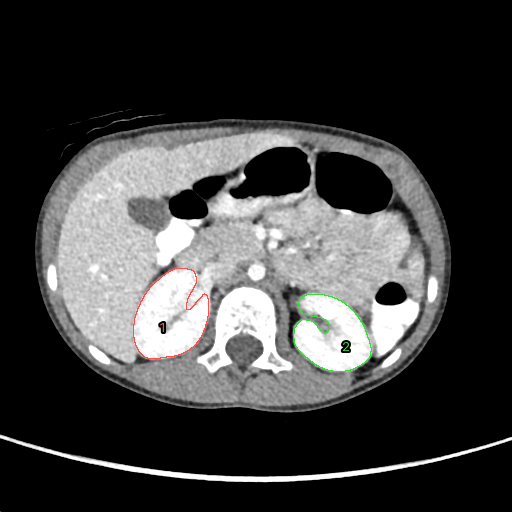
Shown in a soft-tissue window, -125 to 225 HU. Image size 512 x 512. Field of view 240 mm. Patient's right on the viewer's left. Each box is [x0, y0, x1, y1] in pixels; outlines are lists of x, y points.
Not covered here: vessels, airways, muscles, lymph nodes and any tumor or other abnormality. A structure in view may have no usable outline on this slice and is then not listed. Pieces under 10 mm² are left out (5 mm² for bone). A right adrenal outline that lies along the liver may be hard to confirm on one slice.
Transverse CT slice, girl, 4 years old, contrast given.
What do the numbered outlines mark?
1: right kidney
2: left kidney
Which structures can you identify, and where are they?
- Liver: outline 248,133 272,134 289,141 264,147 227,171 203,175 164,199 146,194 129,195 125,199 125,216 151,235 155,256 154,272 135,305 132,317 135,359 123,361 91,342 79,330 66,307 58,274 61,230 79,190 101,167 128,151 145,146 173,150 199,141; about 40.6 cm² on this slice
- Gallbladder: [125, 196, 170, 230]; about 2.6 cm² on this slice
- Right kidney: outline 174,268 191,269 196,276 196,283 187,299 187,309 202,294 207,295 208,316 205,328 199,340 189,350 174,356 147,358 138,351 134,342 134,317 149,287; about 11.1 cm² on this slice
- Large intestine: outline 214,175 224,176 225,182 209,200 209,220 196,232 193,240 157,274 158,261 155,238 159,232 165,230 172,223 168,199 196,181; outline 318,149 348,152 378,162 394,184 394,196 390,205 375,215 353,215 323,203 314,191 314,152; outline 388,280 401,282 405,286 407,293 417,300 419,308 414,321 404,334 386,353 377,357 373,353 368,324 374,292 382,283; about 22.1 cm² on this slice
- Duodenum: outline 216,226 218,228 215,236 215,255 209,262 198,269 195,269 190,266 179,266 175,263 176,258 195,243 200,233; [272, 253, 316, 288]; about 4.7 cm² on this slice
- Stomach: outline 286,144 300,145 311,154 312,184 309,193 295,203 271,206 247,220 214,220 211,216 212,200 238,175 240,166 259,152; about 11.5 cm² on this slice
- Pancreas: [217, 227, 260, 262]; about 2.8 cm² on this slice
- Spinal canal: [230, 337, 258, 363]
- Small intestine: outline 310,194 322,205 344,215 367,218 389,211 399,212 409,236 422,250 424,288 421,297 415,298 402,280 385,279 374,287 369,310 362,315 340,297 314,291 318,268 310,254 322,241 322,233 308,232 293,237 264,222 264,216 270,209 299,204; about 21.4 cm² on this slice
- Left kidney: outline 306,294 332,296 355,312 365,328 371,347 370,356 364,363 345,371 327,370 314,364 297,349 293,333 294,327 301,319 313,321 324,332 329,328 324,319 300,311 298,301; about 9.7 cm² on this slice
- Skeleton: [47, 265, 57, 290]; [89, 345, 109, 363]; outline 237,288 261,291 270,299 276,329 275,351 283,360 291,364 290,369 275,372 270,368 254,366 252,364 263,353 263,344 257,337 238,334 232,335 225,343 225,352 230,363 211,372 198,361 198,358 210,351 214,345 216,317 222,300; [382, 349, 400, 367]; [428, 278, 437, 301]
- Outer skin contour: outline 220,118 294,120 360,132 397,147 426,179 439,203 449,235 451,270 447,299 439,323 424,347 403,370 385,383 342,403 300,413 183,408 151,399 103,377 71,350 56,329 40,292 34,245 40,207 64,163 83,144 112,130 157,122